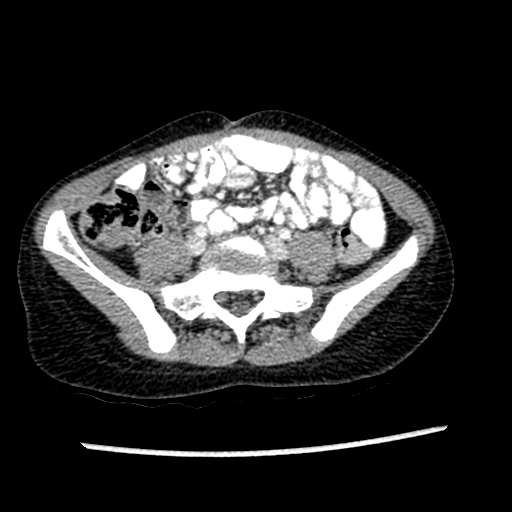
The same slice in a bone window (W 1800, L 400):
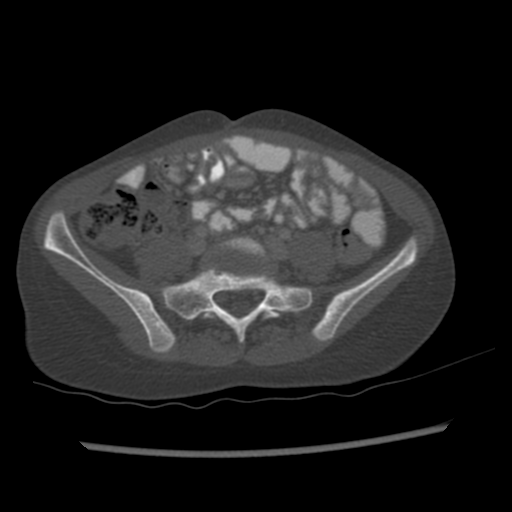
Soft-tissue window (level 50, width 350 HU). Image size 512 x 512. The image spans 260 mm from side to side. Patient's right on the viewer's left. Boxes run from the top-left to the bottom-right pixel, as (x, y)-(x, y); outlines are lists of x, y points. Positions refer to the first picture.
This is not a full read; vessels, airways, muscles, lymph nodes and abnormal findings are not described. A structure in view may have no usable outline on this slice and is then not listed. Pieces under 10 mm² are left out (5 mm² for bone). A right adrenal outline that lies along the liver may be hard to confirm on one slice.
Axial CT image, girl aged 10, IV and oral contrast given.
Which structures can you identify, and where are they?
- Small intestine: outline (141, 162) (143, 162) (145, 165) (145, 172) (141, 184) (136, 190) (132, 190) (114, 183) (114, 180) (117, 177); outline (232, 135) (246, 135) (321, 152) (359, 175) (377, 191) (381, 201) (386, 222) (382, 247) (377, 251) (371, 250) (352, 230) (349, 219) (336, 226) (321, 217) (315, 225) (297, 230) (271, 220) (258, 220) (242, 223) (234, 230) (216, 236) (211, 235) (205, 223) (193, 222) (191, 202) (194, 199) (211, 198) (224, 206) (253, 205) (289, 188) (294, 167) (291, 161) (279, 173) (256, 169) (256, 180) (246, 188) (210, 187) (195, 194) (183, 189) (189, 179) (187, 175) (182, 185) (174, 185) (150, 161) (155, 157) (198, 150); about 38.0 cm² on this slice
- Large intestine: outline (148, 178) (188, 203) (190, 213) (186, 226) (176, 233) (134, 247) (106, 250) (90, 244) (79, 227) (82, 210) (113, 187) (136, 193); (335, 227)-(369, 266); about 16.7 cm² on this slice
- Skeleton: outline (57, 211) (63, 212) (73, 238) (94, 266) (115, 282) (138, 289) (148, 295) (155, 310) (175, 337) (175, 342) (167, 352) (157, 352) (149, 346) (144, 328) (136, 315) (110, 288) (69, 259) (43, 247) (48, 220); outline (211, 268) (218, 273) (230, 272) (239, 276) (263, 274) (280, 286) (309, 289) (312, 300) (304, 309) (281, 311) (276, 317) (265, 317) (264, 313) (260, 312) (246, 327) (244, 339) (240, 342) (234, 329) (216, 315) (205, 317) (200, 313) (192, 319) (186, 319) (170, 310) (164, 302) (162, 288) (179, 286) with a hole (245, 288) (262, 289) (265, 295) (250, 312) (240, 318) (220, 307) (213, 299) (213, 295) (218, 291); outline (236, 237) (256, 241) (263, 248) (263, 254) (254, 254) (251, 252) (247, 253) (241, 248) (231, 247) (224, 243); outline (412, 237) (415, 239) (417, 245) (414, 262) (390, 276) (356, 303) (342, 319) (331, 338) (323, 341) (316, 338) (312, 330) (322, 318) (326, 307) (333, 297) (337, 293) (360, 283) (381, 269)
- Outer skin contour: outline (264, 110) (298, 114) (338, 132) (407, 173) (427, 192) (447, 235) (454, 274) (449, 304) (431, 334) (391, 370) (368, 379) (328, 386) (240, 386) (179, 398) (134, 399) (73, 387) (42, 371) (28, 348) (17, 273) (22, 231) (42, 195) (75, 170) (182, 116) (207, 111) (238, 117)